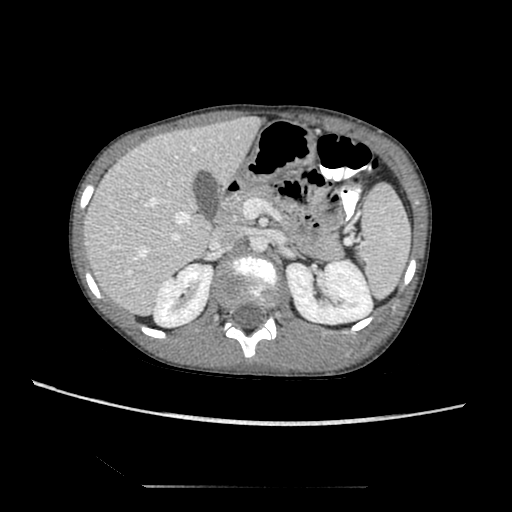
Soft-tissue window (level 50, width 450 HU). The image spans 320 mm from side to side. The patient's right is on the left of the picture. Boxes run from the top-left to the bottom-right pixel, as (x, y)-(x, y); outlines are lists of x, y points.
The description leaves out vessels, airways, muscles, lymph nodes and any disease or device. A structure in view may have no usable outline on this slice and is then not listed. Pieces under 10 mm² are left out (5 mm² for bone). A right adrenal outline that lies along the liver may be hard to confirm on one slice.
CT, axial slice, 10-year-old boy.
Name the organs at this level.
Liver, right kidney, gallbladder, duodenum, spinal canal, pancreas, stomach, small intestine, left kidney, large intestine and spleen.
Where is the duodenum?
Outline (234, 176) (237, 176) (249, 187) (238, 199) (233, 207) (232, 223) (230, 225) (225, 226) (220, 224) (218, 221) (222, 192) (225, 186).
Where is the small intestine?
Outline (309, 167) (316, 169) (325, 179) (337, 185) (342, 213) (339, 232) (334, 233) (326, 228) (323, 231) (323, 248) (315, 256) (304, 255) (289, 239) (274, 203) (272, 189) (275, 181) (283, 175).
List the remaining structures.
- Liver: outline (250, 116) (258, 117) (260, 124) (231, 176) (220, 183) (209, 171) (200, 169) (193, 177) (195, 205) (211, 226) (205, 250) (155, 286) (148, 314) (132, 312) (112, 300) (100, 287) (83, 242) (88, 208) (104, 176) (133, 148) (152, 137)
- Right kidney: outline (191, 264) (209, 264) (213, 270) (204, 307) (197, 316) (182, 325) (165, 327) (157, 324) (154, 320) (153, 312) (158, 287)
- Gallbladder: outline (200, 171) (207, 172) (211, 175) (219, 189) (219, 202) (216, 213) (212, 220) (208, 219) (204, 215) (195, 199) (194, 180)
- Spinal canal: outline (250, 302) (258, 305) (263, 310) (263, 314) (261, 319) (254, 326) (246, 328) (236, 319) (234, 315) (234, 310) (238, 305)
- Pancreas: outline (256, 186) (268, 186) (272, 190) (271, 195) (267, 199) (258, 196) (247, 197) (242, 205) (242, 216) (245, 221) (251, 223) (240, 223) (236, 221) (235, 218) (236, 206) (245, 194) (250, 189); outline (326, 231) (332, 234) (337, 240) (342, 252) (341, 257) (334, 259) (319, 259) (318, 257) (324, 252) (325, 249)
- Stomach: outline (276, 119) (298, 123) (310, 131) (313, 139) (311, 160) (302, 167) (288, 170) (263, 183) (249, 183) (241, 178) (240, 168) (249, 155) (261, 129)
- Left kidney: outline (333, 261) (352, 262) (360, 270) (371, 297) (372, 308) (365, 316) (348, 322) (324, 324) (310, 321) (298, 311) (294, 304) (286, 277) (286, 267) (291, 263) (299, 263) (307, 267) (312, 275) (317, 300) (322, 305) (332, 306) (335, 300) (324, 289) (323, 275) (325, 267)
- Large intestine: outline (323, 132) (338, 132) (361, 140) (376, 151) (384, 163) (384, 167) (379, 173) (365, 170) (361, 172) (361, 197) (347, 220) (345, 220) (340, 183) (326, 178) (314, 158) (316, 137)
- Spleen: outline (380, 182) (388, 184) (402, 204) (409, 224) (410, 247) (395, 286) (385, 296) (377, 298) (370, 289) (362, 264) (360, 243) (363, 203) (368, 193)
- Skeleton: (80, 186)-(93, 207); (86, 273)-(100, 297); (142, 327)-(165, 338); outline (270, 318) (273, 320) (276, 328) (275, 337) (268, 340) (261, 339) (258, 341) (255, 345) (255, 352) (250, 357) (245, 356) (240, 343) (235, 338) (228, 337) (226, 335) (227, 331) (224, 329) (226, 324) (230, 323) (231, 327) (238, 329) (246, 337) (251, 337) (258, 330) (261, 329); outline (248, 257) (256, 259) (260, 258) (269, 262) (273, 266) (276, 278) (272, 285) (270, 283) (264, 282) (261, 278) (258, 279) (251, 275) (244, 275) (240, 272) (236, 273) (236, 270) (233, 267) (234, 261) (240, 258); (251, 284)-(264, 295); (352, 317)-(371, 331); (404, 260)-(415, 284)
- Outer skin contour: outline (226, 104) (312, 106) (341, 112) (390, 135) (416, 163) (431, 206) (431, 236) (425, 274) (402, 328) (385, 350) (364, 367) (319, 379) (208, 375) (186, 371) (156, 361) (139, 351) (95, 310) (84, 295) (70, 260) (68, 226) (76, 188) (90, 163) (111, 141) (130, 130) (185, 112)